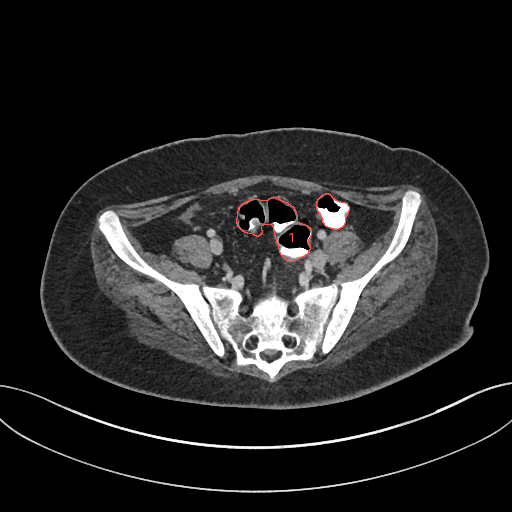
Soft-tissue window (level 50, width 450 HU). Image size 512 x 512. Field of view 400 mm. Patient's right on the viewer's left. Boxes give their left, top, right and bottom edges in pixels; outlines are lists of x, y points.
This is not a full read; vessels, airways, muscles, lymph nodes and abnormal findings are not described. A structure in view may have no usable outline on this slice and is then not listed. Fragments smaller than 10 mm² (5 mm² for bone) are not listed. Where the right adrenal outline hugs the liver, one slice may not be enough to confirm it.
Pediatric CT, axial slice, male, 15 years old, with contrast.
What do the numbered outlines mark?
1: large intestine
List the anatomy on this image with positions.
[{"structure": "large intestine", "location": ["outline (273, 196) (293, 206) (297, 214) (297, 221) (311, 229) (308, 240) (310, 245) (308, 253) (293, 261) (287, 261) (280, 254) (273, 227) (270, 224) (262, 225) (262, 233) (256, 236) (242, 231) (236, 223) (238, 207) (242, 203) (251, 199) (267, 200)", "left=316, top=193, right=349, bottom=229"]},
{"structure": "bones", "location": ["outline (105, 212) (111, 212) (117, 217) (131, 246) (152, 269) (174, 282) (195, 284) (198, 287) (201, 297) (208, 307) (209, 317) (214, 329) (222, 343) (222, 355) (218, 355) (213, 350) (184, 303) (174, 291) (154, 277) (133, 268) (114, 251) (100, 228) (99, 220)", "outline (334, 284) (337, 292) (311, 357) (287, 361) (273, 377) (253, 363) (238, 364) (236, 350) (222, 333) (221, 325) (214, 318) (214, 308) (204, 292) (204, 287) (238, 292) (241, 300) (237, 312) (245, 318) (260, 303) (275, 297) (285, 304) (285, 314) (293, 318) (299, 313) (295, 300) (300, 294) with a hole (253, 333) (259, 338) (258, 346) (248, 352) (243, 344) with a hole (285, 333) (296, 337) (298, 344) (294, 348) (283, 345) (281, 336) with a hole (265, 348) (280, 349) (282, 356) (269, 364) (259, 357) (259, 352)", "outline (409, 192) (415, 192) (419, 195) (419, 203) (404, 246) (363, 287) (345, 329) (331, 349) (325, 353) (322, 350) (322, 345) (326, 329) (340, 300) (341, 285) (344, 282) (353, 281) (364, 276) (386, 252) (400, 220) (403, 199)"]},
{"structure": "skin surface", "location": ["outline (277, 128) (332, 130) (364, 136) (394, 148) (415, 150) (437, 162) (458, 180) (477, 210) (489, 257) (468, 339) (446, 357) (391, 385) (350, 401) (305, 409) (241, 409) (164, 399) (105, 381) (71, 360) (48, 328) (40, 287) (52, 234) (74, 193) (98, 172) (150, 148) (189, 138)"]}]